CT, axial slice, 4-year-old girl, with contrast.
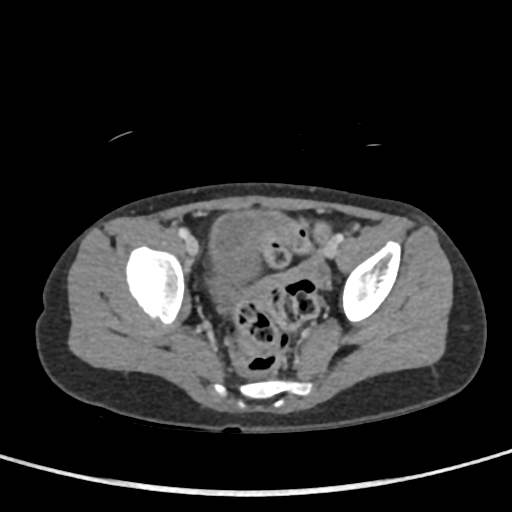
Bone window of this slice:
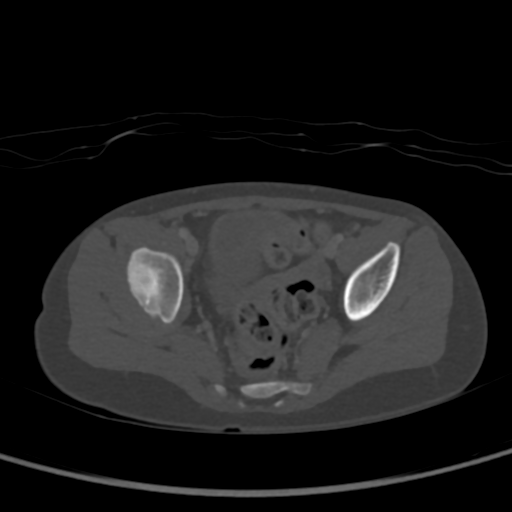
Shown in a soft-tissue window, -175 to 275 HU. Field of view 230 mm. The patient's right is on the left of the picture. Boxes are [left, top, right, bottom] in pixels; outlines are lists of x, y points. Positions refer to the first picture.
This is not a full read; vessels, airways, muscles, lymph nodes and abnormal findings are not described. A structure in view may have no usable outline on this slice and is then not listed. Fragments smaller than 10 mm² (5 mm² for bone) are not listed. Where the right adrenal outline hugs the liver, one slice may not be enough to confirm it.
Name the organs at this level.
Large bowel, bladder, rectum and gonad.
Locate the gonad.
At [309, 261, 330, 280].
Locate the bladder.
Outline 242,209 279,211 291,222 287,227 261,237 261,273 236,297 222,300 212,286 210,229 221,214.
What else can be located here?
Large bowel: [261, 216, 331, 269]; [262, 275, 320, 331]
Rectum: outline 242,299 257,301 289,334 289,344 281,365 270,376 245,379 234,370 228,350 228,319 234,305
Bone: outline 144,246 172,255 181,268 183,294 179,309 170,323 164,323 158,316 152,317 130,291 127,281 127,264 131,253; [215, 385, 224, 394]; [240, 381, 310, 397]; outline 389,241 398,244 400,249 394,282 387,295 368,316 352,321 347,317 343,307 343,292 346,282 350,274 360,264 378,252
Body surface (skin): outline 238,182 313,185 396,200 421,210 436,222 469,266 483,303 485,348 480,365 469,383 445,401 396,417 346,427 283,433 169,429 95,407 60,389 40,362 36,325 46,281 67,247 98,219 130,202 185,188